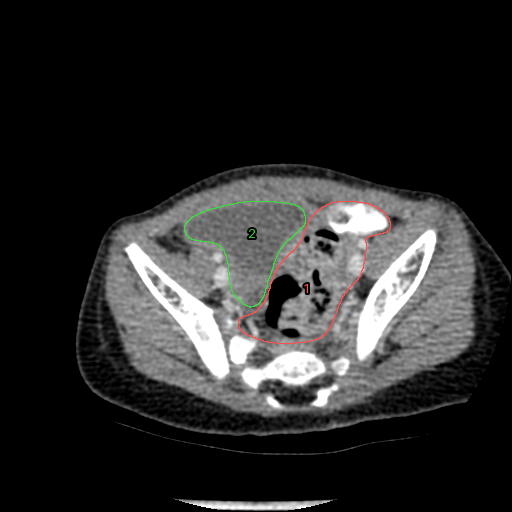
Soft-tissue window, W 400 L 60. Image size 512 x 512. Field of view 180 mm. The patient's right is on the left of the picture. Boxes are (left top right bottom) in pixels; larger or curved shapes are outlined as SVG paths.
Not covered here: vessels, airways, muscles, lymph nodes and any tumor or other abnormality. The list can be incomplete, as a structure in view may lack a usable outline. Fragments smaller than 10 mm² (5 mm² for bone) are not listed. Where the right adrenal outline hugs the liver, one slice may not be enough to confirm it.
Transverse CT slice, girl under 2 years old, with intravenous and oral contrast.
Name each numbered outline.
1: large intestine
2: urinary bladder
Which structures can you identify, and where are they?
| Organ or tissue | Where |
|---|---|
| Large intestine | outline M337 201H357L376 206L389 218L390 228L365 240L361 274L342 297L328 330L317 339L295 343L263 341L242 332L238 326L239 318L254 312L262 304L274 272L299 243L310 217L326 204Z; about 13.8 cm² on this slice |
| Urinary bladder | outline M244 201L295 204L305 215L304 225L278 252L262 299L250 307L231 290L228 264L221 247L212 242L191 239L184 231L185 223L192 216Z; about 8.6 cm² on this slice |
| Skeleton | outline M133 243L166 275L213 311L212 317L220 333L228 363V372L225 375L218 377L209 369L185 330L144 283L126 251V248Z; (229 336 253 364); outline M290 351L307 352L312 354L323 364L324 370L305 382L297 384L288 383L280 378L266 377L261 379L256 387H252L244 381L242 372L246 368L255 370L263 369L278 356Z; (268 398 277 405); (313 385 337 406); (333 358 349 374); outline M428 230H432L435 234V243L422 278L405 303L386 324L374 347L363 358H359L356 351L358 321L370 291L391 264Z |
| Outer skin contour | outline M265 163L321 166L384 184L430 192L450 200L470 218L510 266L507 299L510 308L479 378L463 398L416 415L329 431L236 437L195 433L151 421L108 402L88 385L77 362L76 328L88 275L107 231L126 216L198 180L225 170Z |